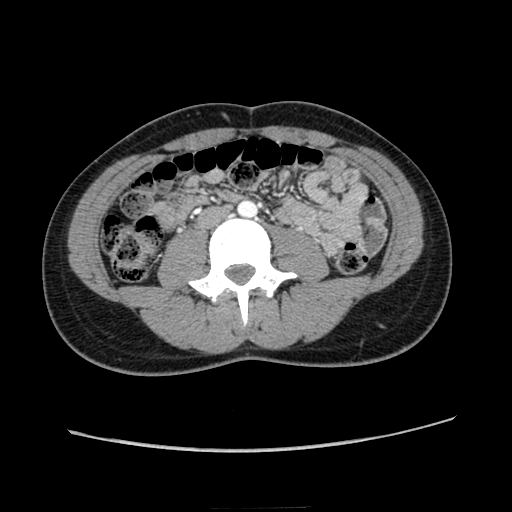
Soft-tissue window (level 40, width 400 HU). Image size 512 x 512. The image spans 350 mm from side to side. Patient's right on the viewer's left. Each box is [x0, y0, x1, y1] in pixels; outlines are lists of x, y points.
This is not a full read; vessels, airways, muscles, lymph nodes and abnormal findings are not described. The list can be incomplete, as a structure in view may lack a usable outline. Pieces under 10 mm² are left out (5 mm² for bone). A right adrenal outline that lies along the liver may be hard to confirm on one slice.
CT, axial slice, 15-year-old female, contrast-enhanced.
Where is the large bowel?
Outline 109,212 117,215 127,225 146,213 154,214 161,224 162,245 154,256 145,259 147,273 137,282 120,280 112,272 110,261 102,251 100,243 102,221; [336, 240, 368, 274]; area 19.0 cm².
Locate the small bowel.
Outline 252,134 318,148 359,170 361,181 379,199 386,214 387,236 379,251 371,256 355,240 346,239 336,253 330,255 319,240 301,226 284,224 277,219 274,209 288,194 315,209 322,206 306,195 303,182 311,172 301,167 290,169 279,189 280,167 272,169 255,190 239,189 227,178 217,183 202,181 196,186 186,186 184,182 188,176 178,175 171,185 174,192 202,194 210,203 193,207 185,222 169,232 153,212 129,218 122,211 119,204 122,193 138,175 151,169 158,161; outline 214,188 227,189 235,194 244,196 246,198 234,203 228,202 222,199 216,193; area 72.8 cm².
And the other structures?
- Bone: outline 232,220 244,220 261,226 269,240 269,262 272,267 280,272 292,272 296,275 282,280 271,296 259,286 250,289 245,323 235,291 226,288 213,301 211,296 203,294 189,283 209,273 210,239 216,230 with a hole 242,263 253,266 255,273 247,283 237,285 224,275 224,270 232,264
- Body surface (skin): outline 286,100 319,104 359,120 409,157 430,183 443,209 451,241 449,290 431,329 412,347 393,357 345,367 312,367 251,359 190,373 133,375 106,369 76,353 52,322 42,282 42,252 48,224 73,180 119,140 175,110 212,102 254,106